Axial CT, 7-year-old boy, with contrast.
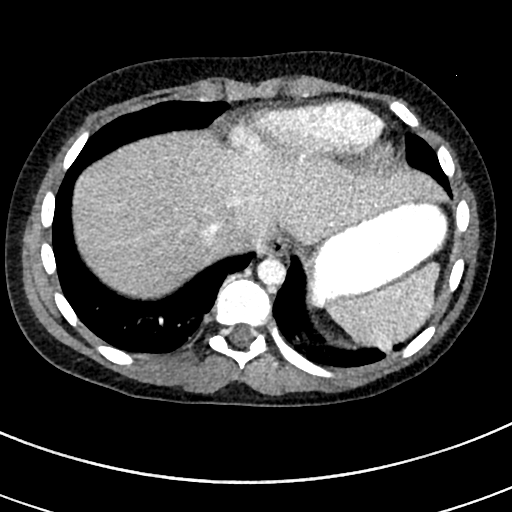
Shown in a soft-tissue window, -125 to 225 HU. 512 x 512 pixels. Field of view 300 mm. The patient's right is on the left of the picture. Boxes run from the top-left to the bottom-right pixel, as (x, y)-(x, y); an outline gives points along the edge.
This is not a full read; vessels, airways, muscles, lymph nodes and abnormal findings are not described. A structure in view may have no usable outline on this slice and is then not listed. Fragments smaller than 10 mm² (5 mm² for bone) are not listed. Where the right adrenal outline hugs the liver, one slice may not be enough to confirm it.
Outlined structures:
| Organ or tissue | Where |
|---|---|
| Right lung | outline (163, 102) (223, 102) (226, 106) (202, 127) (168, 129) (137, 137) (89, 162) (78, 173) (69, 200) (71, 239) (78, 260) (96, 283) (117, 300) (130, 306) (151, 306) (155, 310) (179, 300) (194, 281) (213, 268) (244, 258) (247, 262) (240, 269) (225, 274) (206, 311) (199, 309) (183, 322) (167, 317) (167, 309) (137, 317) (135, 325) (141, 326) (142, 330) (149, 322) (156, 323) (153, 334) (158, 328) (163, 329) (166, 323) (178, 330) (197, 322) (173, 349) (144, 351) (110, 343) (79, 317) (60, 282) (54, 254) (53, 225) (60, 187) (86, 143) (121, 116) |
| Liver | outline (183, 130) (212, 132) (233, 151) (258, 161) (267, 161) (293, 150) (318, 152) (368, 179) (384, 178) (409, 166) (437, 182) (448, 199) (402, 201) (308, 244) (298, 242) (283, 229) (272, 229) (251, 249) (212, 261) (161, 300) (143, 302) (130, 299) (103, 284) (80, 257) (71, 226) (74, 183) (87, 166) (126, 144) |
| Heart | outline (330, 97) (364, 102) (394, 119) (403, 130) (405, 162) (390, 173) (371, 177) (335, 156) (315, 149) (290, 148) (269, 158) (255, 158) (232, 148) (216, 128) (218, 118) (238, 104) |
| Vertebral canal | (228, 324)-(253, 347) |
| Esophagus | (260, 232)-(291, 257) |
| Left lung | (274, 261)-(305, 332); (334, 350)-(380, 365); outline (408, 135) (420, 138) (433, 151) (439, 164) (439, 167) (445, 175) (445, 186) (428, 172) (418, 167) (415, 167) (408, 162) (408, 158) (406, 155) (406, 137) |
| Stomach | outline (412, 201) (434, 202) (445, 211) (449, 231) (441, 249) (381, 287) (333, 301) (321, 308) (312, 307) (307, 291) (310, 248) (349, 226) |
| Spleen | outline (432, 260) (436, 260) (440, 267) (433, 289) (432, 311) (415, 333) (401, 341) (383, 346) (357, 343) (326, 311) (332, 304) (394, 284) |
| Bone | (41, 192)-(54, 226); (41, 244)-(55, 273); outline (57, 293) (60, 294) (66, 300) (75, 314) (76, 322) (74, 325) (66, 319) (57, 306) (55, 301) (55, 295); outline (84, 133) (87, 134) (85, 142) (73, 161) (68, 167) (65, 168) (63, 164) (66, 154) (73, 144); outline (100, 346) (114, 348) (123, 352) (131, 359) (131, 362) (128, 364) (119, 364) (108, 359) (98, 349); outline (218, 335) (223, 338) (229, 349) (238, 352) (248, 352) (250, 350) (250, 345) (252, 342) (259, 335) (261, 335) (264, 339) (265, 349) (249, 359) (241, 368) (234, 358) (214, 349) (210, 345) (210, 338); (217, 280)-(269, 325); outline (274, 328) (276, 329) (277, 334) (281, 340) (288, 347) (315, 366) (328, 372) (330, 375) (322, 376) (312, 374) (290, 362) (282, 353) (272, 334); outline (394, 102) (403, 105) (416, 119) (417, 124) (410, 125) (405, 122) (391, 108) (391, 105); outline (429, 327) (433, 327) (434, 329) (431, 337) (417, 351) (405, 357) (404, 351) (408, 345); (438, 147)-(454, 175); (449, 259)-(463, 290); (456, 201)-(469, 231) |
| Body surface (skin) | outline (301, 50) (358, 54) (408, 72) (428, 86) (453, 111) (475, 143) (493, 189) (495, 244) (479, 305) (451, 346) (418, 375) (377, 395) (301, 407) (177, 403) (132, 397) (71, 375) (46, 360) (28, 341) (12, 311) (1, 265) (1, 244) (18, 175) (55, 114) (89, 83) (132, 64) (176, 57) (258, 56) |